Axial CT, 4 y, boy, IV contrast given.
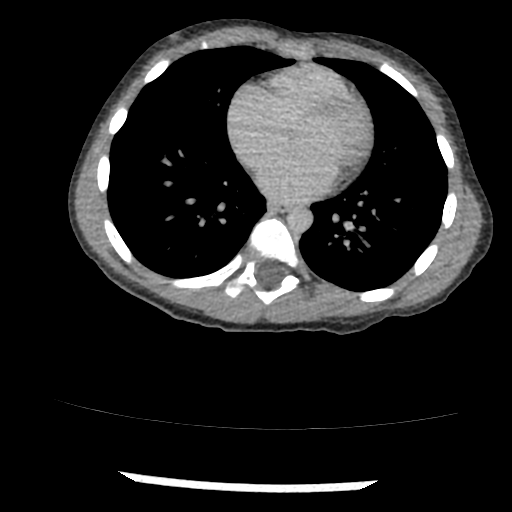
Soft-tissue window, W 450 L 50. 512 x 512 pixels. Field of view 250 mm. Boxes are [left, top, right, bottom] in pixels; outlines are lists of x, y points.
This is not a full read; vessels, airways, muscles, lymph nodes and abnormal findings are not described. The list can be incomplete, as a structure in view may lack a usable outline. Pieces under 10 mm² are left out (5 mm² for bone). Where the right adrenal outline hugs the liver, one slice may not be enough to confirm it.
Structures:
| Organ or tissue | Where |
|---|---|
| Spinal canal | [256, 261, 283, 291] |
| Right lung | outline 233,46 249,48 249,76 233,92 225,112 229,147 249,178 249,234 236,253 218,269 191,277 171,277 151,269 132,252 110,214 108,186 112,141 142,89 177,60 200,50 with a hole 221,201 226,203 226,208 212,218 210,216 with a hole 197,213 206,218 202,228 197,226; 58.1 cm² |
| Left lung | [262, 52, 291, 71]; outline 321,58 367,64 410,94 433,129 447,170 447,192 435,234 411,266 382,287 355,291 337,285 313,271 300,250 302,235 314,223 311,206 338,196 361,176 370,161 375,141 374,119 364,96 352,80 319,62 with a hole 335,211 342,219 350,219 353,213 356,214 355,221 366,227 365,232 359,233 370,244 369,248 355,234 347,233 340,222 334,224 331,221 with a hole 343,235 351,241 349,251 341,243; 44.6 cm² |
| Heart | outline 302,62 328,68 354,86 370,117 372,144 362,168 338,192 310,202 280,202 260,191 238,158 229,137 228,113 235,94 245,83 267,72; 37.7 cm² |
| Esophagus | [267, 203, 286, 212] |
| Bones | [97, 156, 109, 191]; outline 105,220 108,220 113,225 127,247 131,258 128,262 120,256 111,244 105,232; [109, 107, 126, 133]; [144, 60, 168, 81]; outline 238,255 241,257 241,262 239,266 218,285 204,286 200,288 187,288 178,287 173,283 177,280 196,278 212,274 229,264; outline 249,262 253,262 254,264 253,276 255,278 256,283 253,286 247,283 241,284 240,291 234,297 232,297 226,293 226,288 228,286 234,287 236,285 234,282 235,280 244,272; [251, 219, 297, 266]; outline 289,275 297,278 298,282 295,285 295,287 279,295 269,303 265,303 256,294 257,291 271,292 277,290 281,286 283,279; [361, 288, 393, 302]; outline 384,63 386,63 390,67 399,72 413,86 417,94 412,94 396,80 382,71 380,68; [414, 245, 437, 275]; [437, 135, 454, 167]; [442, 193, 456, 227] |
| Skin surface | outline 224,19 256,20 303,32 334,32 370,38 407,54 440,84 459,121 492,218 491,238 484,255 441,302 425,311 392,317 348,333 228,331 184,321 161,311 115,284 87,255 72,228 68,196 76,162 98,113 126,72 153,44 188,26 |